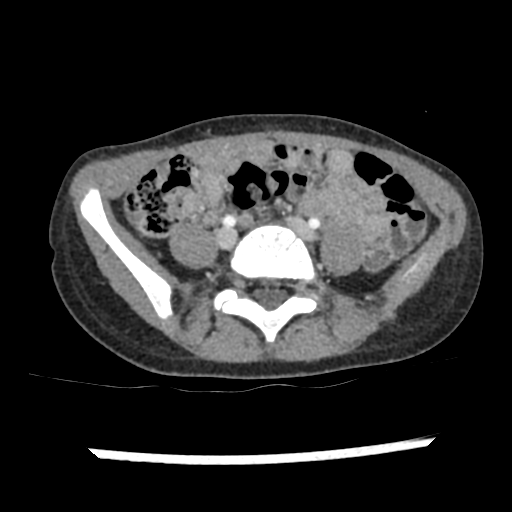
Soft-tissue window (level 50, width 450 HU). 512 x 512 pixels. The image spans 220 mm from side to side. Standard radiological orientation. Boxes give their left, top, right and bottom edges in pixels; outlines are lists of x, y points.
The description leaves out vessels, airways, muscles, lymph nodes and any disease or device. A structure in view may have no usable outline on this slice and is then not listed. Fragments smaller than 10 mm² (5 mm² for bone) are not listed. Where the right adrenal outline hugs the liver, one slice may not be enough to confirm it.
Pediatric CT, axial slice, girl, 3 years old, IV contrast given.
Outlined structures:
- Small bowel: outline (256, 140) (364, 150) (382, 158) (414, 187) (426, 213) (423, 236) (401, 257) (381, 269) (369, 271) (363, 266) (362, 242) (353, 229) (340, 226) (323, 231) (317, 217) (304, 215) (288, 199) (292, 177) (286, 167) (276, 161) (264, 163) (248, 157) (241, 158) (223, 175) (224, 190) (217, 206) (218, 220) (215, 223) (206, 224) (197, 212) (190, 213) (192, 202) (204, 190) (204, 162) (196, 152); left=238, top=213, right=253, bottom=229
- Large bowel: outline (178, 152) (189, 154) (201, 162) (201, 193) (191, 200) (184, 217) (172, 231) (161, 237) (147, 236) (132, 226) (126, 217) (126, 193) (144, 172); outline (243, 159) (268, 168) (287, 171) (290, 175) (288, 189) (282, 195) (262, 205) (258, 205) (249, 211) (244, 212) (239, 210) (230, 202) (225, 177)
- Bone: outline (90, 189) (98, 191) (105, 217) (119, 240) (170, 287) (169, 303) (171, 313) (165, 318) (158, 315) (148, 295) (134, 275) (82, 215) (80, 205); outline (227, 289) (233, 290) (239, 298) (246, 298) (255, 302) (266, 311) (276, 309) (294, 296) (310, 298) (316, 303) (316, 306) (310, 312) (299, 312) (292, 315) (276, 332) (273, 340) (268, 341) (263, 331) (246, 317) (226, 313) (221, 308) (217, 309) (215, 307) (214, 300) (216, 296); outline (269, 225) (287, 228) (302, 241) (313, 268) (314, 274) (311, 279) (248, 277) (232, 267) (231, 261) (239, 243) (256, 228)
- Body surface (skin): outline (240, 114) (309, 114) (352, 122) (439, 162) (462, 181) (479, 216) (482, 268) (468, 311) (447, 337) (408, 359) (316, 376) (264, 380) (189, 378) (162, 375) (137, 367) (105, 348) (76, 322) (56, 289) (49, 237) (56, 196) (71, 166) (81, 156) (97, 148) (141, 140) (209, 118)